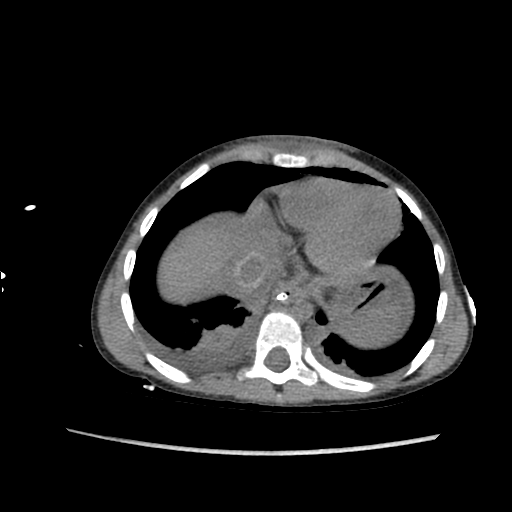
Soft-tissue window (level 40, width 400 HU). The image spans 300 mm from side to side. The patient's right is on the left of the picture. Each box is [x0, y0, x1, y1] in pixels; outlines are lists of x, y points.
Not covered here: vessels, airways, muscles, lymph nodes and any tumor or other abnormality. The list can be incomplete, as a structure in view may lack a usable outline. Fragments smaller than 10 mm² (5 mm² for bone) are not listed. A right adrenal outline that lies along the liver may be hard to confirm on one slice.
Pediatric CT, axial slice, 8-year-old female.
Structures:
Spinal canal: [265, 348, 288, 370]
Right lung: outline 229,162 251,162 303,171 294,179 263,188 243,210 225,209 203,215 180,228 167,243 157,260 154,276 157,295 163,302 188,307 213,298 228,297 235,300 235,306 244,309 246,314 238,325 220,323 210,329 203,327 195,344 188,348 165,344 142,325 132,305 130,280 136,253 158,213 177,193 212,169; 34.8 cm²
Left lung: outline 313,168 345,168 350,172 364,174 371,178 373,181 367,183 365,181 347,181 345,179 339,179 337,177 327,177 321,173 310,172 309,170; [318, 315, 324, 321]; outline 404,206 408,209 407,213 417,219 433,249 439,288 435,318 427,338 406,363 390,371 364,375 349,365 344,357 335,361 326,352 324,342 330,336 336,336 358,352 378,352 399,344 410,331 416,319 417,307 412,283 397,265 380,260 382,253 404,231; 21.2 cm²
Heart: outline 303,178 378,186 395,196 400,208 400,225 361,271 343,278 312,277 260,244 260,227 266,209 286,186; 37.6 cm²
Esophagus: [271, 287, 295, 304]; 1.2 cm²
Liver: outline 195,227 216,227 250,234 253,237 224,266 216,290 192,301 170,301 163,296 159,284 163,256 170,243 180,233; 16.0 cm²
Spleen: [337, 302, 404, 348]; 7.0 cm²
Stomach: [328, 274, 393, 322]; 6.9 cm²
Bones: [121, 294, 133, 329]; [124, 250, 135, 278]; [140, 208, 156, 235]; outline 148,354 179,370 184,374 188,381 174,381 161,373 149,361 147,357; outline 203,165 207,166 205,172 190,183 182,187 181,185 183,181; outline 272,313 289,316 296,323 300,336 300,359 316,375 316,380 310,385 295,378 288,379 283,383 274,383 265,377 244,375 246,371 254,366 257,351 256,343 260,334 260,328 264,319 with a hole 275,345 283,346 290,356 290,366 281,373 269,370 262,362 267,352; [274, 154, 305, 165]; outline 307,348 309,348 314,359 326,369 347,378 367,382 371,384 372,387 367,391 356,391 339,388 327,382 321,377 319,372 306,360 305,353; outline 396,189 399,189 404,192 413,201 420,212 420,217 418,217 411,211 410,208 398,194; outline 430,340 433,340 433,347 431,351 427,357 413,371 408,373 415,357 423,346; [434, 245, 444, 272]; [437, 292, 447, 321]
Skin surface: outline 262,134 314,136 358,148 398,170 427,199 441,221 475,311 471,342 450,375 414,393 377,403 337,407 264,407 168,393 145,378 123,373 104,358 92,335 92,300 100,275 136,209 171,172 193,156 224,142